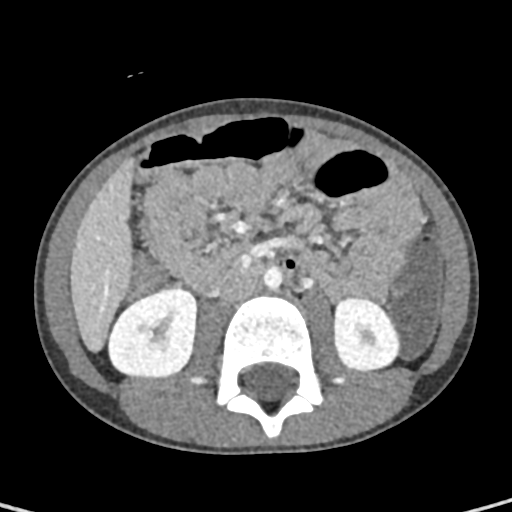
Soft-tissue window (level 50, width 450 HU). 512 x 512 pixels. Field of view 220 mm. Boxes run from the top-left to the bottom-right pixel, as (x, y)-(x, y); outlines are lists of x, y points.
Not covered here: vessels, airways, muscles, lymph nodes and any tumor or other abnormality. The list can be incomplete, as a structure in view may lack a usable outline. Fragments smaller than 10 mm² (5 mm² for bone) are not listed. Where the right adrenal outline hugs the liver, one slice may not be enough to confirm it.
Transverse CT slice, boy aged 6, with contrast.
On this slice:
The liver is at outline (129, 157) (134, 160) (129, 213) (125, 221) (131, 241) (129, 279) (103, 343) (93, 351) (84, 343) (72, 299) (73, 245) (91, 202). The right kidney is at outline (170, 289) (189, 293) (196, 303) (192, 346) (186, 363) (178, 371) (164, 376) (120, 371) (113, 364) (108, 350) (116, 321) (134, 303). Large intestine: outline (137, 249) (145, 251) (152, 261) (169, 277) (169, 280) (155, 291) (135, 301) (127, 302) (125, 300) (126, 293) (132, 274) (134, 252); outline (266, 115) (280, 115) (295, 125) (307, 127) (305, 138) (292, 149) (258, 160) (205, 162) (189, 168) (174, 165) (154, 170) (146, 181) (135, 180) (137, 158) (158, 138) (174, 133) (198, 132) (239, 118); outline (423, 234) (434, 235) (441, 244) (439, 309) (435, 331) (428, 346) (416, 357) (404, 359) (399, 354) (400, 341) (389, 314) (390, 278) (400, 267) (408, 248). Small intestine at outline (311, 131) (361, 144) (384, 157) (404, 173) (419, 200) (420, 228) (406, 247) (399, 265) (389, 275) (387, 293) (381, 301) (362, 296) (347, 296) (333, 301) (308, 276) (300, 277) (293, 284) (288, 283) (280, 264) (282, 256) (303, 248) (328, 251) (321, 234) (297, 233) (293, 221) (257, 231) (245, 252) (231, 264) (209, 275) (196, 289) (181, 282) (160, 263) (142, 214) (142, 203) (155, 172) (176, 168) (190, 173) (204, 164) (227, 162) (257, 165) (266, 158) (297, 149). The duodenum is at outline (256, 264) (261, 264) (263, 267) (262, 272) (259, 274) (233, 274) (230, 275) (210, 292) (203, 293) (200, 291) (200, 287) (204, 282) (214, 274) (222, 270) (229, 268) (247, 268). The left kidney is at outline (349, 298) (360, 298) (375, 304) (391, 322) (398, 345) (395, 357) (388, 364) (376, 369) (356, 369) (346, 365) (338, 356) (334, 341) (335, 311) (341, 301). Bones at outline (267, 297) (281, 298) (301, 314) (309, 337) (313, 372) (322, 397) (319, 404) (312, 405) (310, 412) (287, 416) (279, 433) (272, 437) (252, 415) (232, 411) (226, 403) (217, 401) (224, 343) (230, 322) (243, 303) with a hole (261, 361) (282, 363) (300, 374) (296, 395) (271, 417) (253, 400) (238, 394) (237, 373) (243, 367). Skin surface: outline (244, 98) (323, 106) (378, 128) (409, 148) (437, 174) (454, 197) (468, 225) (477, 259) (479, 293) (477, 318) (467, 353) (448, 384) (428, 404) (397, 425) (362, 441) (317, 451) (247, 455) (208, 454) (157, 445) (116, 429) (83, 407) (60, 382) (44, 353) (34, 311) (36, 257) (46, 224) (69, 184) (112, 143) (158, 118) (197, 104).